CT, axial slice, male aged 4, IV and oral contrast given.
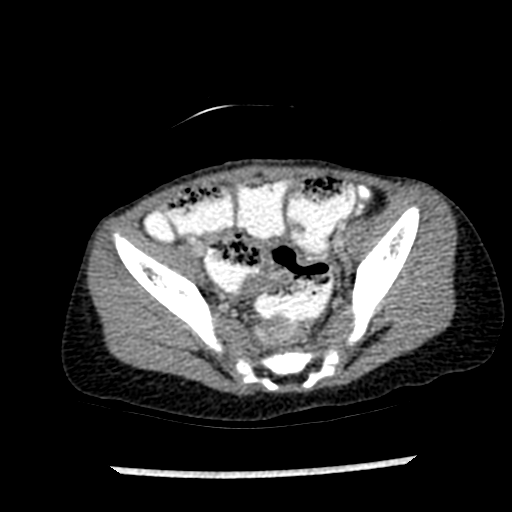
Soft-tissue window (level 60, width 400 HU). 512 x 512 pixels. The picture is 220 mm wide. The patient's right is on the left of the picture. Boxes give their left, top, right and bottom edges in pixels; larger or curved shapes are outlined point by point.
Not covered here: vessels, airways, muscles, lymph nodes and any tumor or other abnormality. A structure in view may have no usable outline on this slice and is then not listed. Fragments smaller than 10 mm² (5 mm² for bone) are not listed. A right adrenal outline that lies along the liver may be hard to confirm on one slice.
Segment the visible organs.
[{"structure": "large intestine", "location": ["outline (303, 175) (351, 178) (356, 184) (355, 205) (352, 214) (341, 218) (333, 228) (333, 286) (307, 339) (299, 344) (264, 347) (252, 329) (252, 325) (262, 318) (260, 311) (248, 297) (230, 293) (212, 283) (203, 263) (208, 248) (202, 239) (196, 235) (185, 235) (173, 243) (157, 242) (147, 233) (140, 218) (150, 208) (161, 206) (191, 186) (265, 182)"]},
{"structure": "skeleton", "location": ["outline (116, 233) (146, 255) (189, 280) (196, 287) (210, 312) (213, 334) (221, 348) (219, 351) (210, 347) (186, 322) (158, 301) (130, 273) (116, 248) (114, 236)", "left=236, top=360, right=258, bottom=382", "left=261, top=379, right=277, bottom=390", "left=263, top=352, right=311, bottom=373", "outline (331, 350) (336, 352) (338, 357) (337, 362) (332, 365) (334, 368) (333, 373) (331, 375) (323, 376) (319, 378) (311, 386) (305, 387) (303, 385) (309, 378) (310, 374) (318, 373) (322, 369) (326, 356)", "outline (412, 207) (418, 210) (418, 225) (407, 257) (373, 311) (364, 332) (358, 339) (350, 342) (349, 337) (354, 330) (352, 293) (357, 269) (402, 214)"]},
{"structure": "outer skin contour", "location": ["outline (246, 158) (322, 160) (414, 178) (445, 194) (477, 231) (499, 283) (503, 314) (488, 356) (466, 371) (371, 401) (256, 422) (183, 417) (100, 399) (76, 388) (62, 363) (62, 331) (80, 261) (96, 226) (117, 208) (166, 182) (201, 168)"]}]